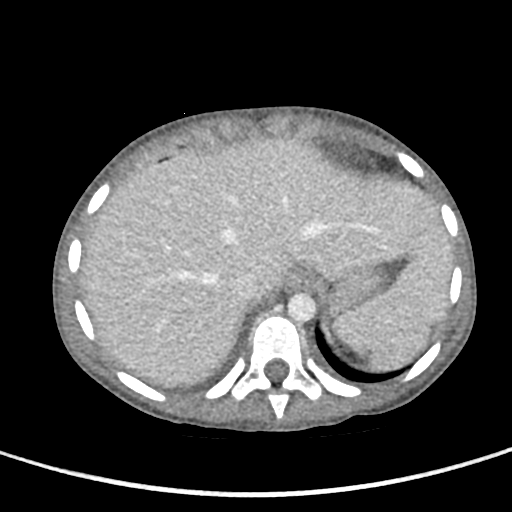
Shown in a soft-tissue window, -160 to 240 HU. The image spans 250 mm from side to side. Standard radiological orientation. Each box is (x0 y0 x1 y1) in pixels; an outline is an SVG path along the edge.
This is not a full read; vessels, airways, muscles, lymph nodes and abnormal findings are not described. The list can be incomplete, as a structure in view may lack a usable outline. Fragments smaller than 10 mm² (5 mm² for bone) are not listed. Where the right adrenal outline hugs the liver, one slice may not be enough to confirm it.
CT, axial slice, girl aged 5, with contrast.
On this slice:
The liver is at outline M267 140L304 144L326 165L352 176L396 180L414 186L437 209L446 245L434 252L400 253L335 280L311 265L292 261L277 288L269 293L260 291L253 273H242L232 284L234 295L243 302L240 324L233 347L222 365L209 376L184 385H160L143 379L108 354L98 337L86 302L83 259L98 214L123 182L151 164Z. Vertebral canal at (264 359 286 380). The esophagus is at (286 273 302 289). The stomach is at outline M378 265H381L387 273L388 282L386 286L376 294L331 317L328 315L326 303L305 286L306 277L313 272L319 273L330 282H336Z. The left lung is at outline M321 341L337 361L349 369L359 372L361 374H367L369 376H375L380 378L369 381H358L343 375L339 371H337L325 357L320 345Z. Left adrenal: (321 322 333 344). Spleen: outline M448 245L453 252L452 267L448 296L440 320L406 363L389 369L372 367L337 336L333 329L335 320L389 289L417 258L439 252Z. Bone: (68 239 81 271); (75 301 93 339); (88 184 108 213); outline M119 372H123L139 380L148 387L160 393L164 397V399H152L133 390L121 381L118 376Z; outline M240 358L243 360L244 363L243 369L229 389L225 393L215 398L207 397V392L229 373Z; outline M278 316L286 319L295 327L299 340L301 366L309 378L319 386L321 392L315 399H311L300 389L285 388L282 384L289 374V364L281 357H273L263 367V373L270 383L269 387L254 388L241 399H237L232 394V390L250 369L255 330L264 320Z; (269 394 288 417); outline M309 359H311L317 367L329 376L342 383L357 388L359 390V393L354 396H343L328 390L308 366L307 362Z; (398 153 422 176); outline M437 343L439 344V350L432 361L417 375L407 380L405 378L415 363L431 347Z; (441 205 457 235); (450 267 461 302). Body surface (skin) at outline M267 106L319 107L357 116L400 140L436 173L457 205L471 244L476 286L471 330L459 353L437 379L407 403L384 413L328 427L286 432L226 431L159 419L126 403L95 381L75 362L64 345L56 323L52 296L54 259L60 236L88 185L120 150L136 138L158 126L194 114Z.